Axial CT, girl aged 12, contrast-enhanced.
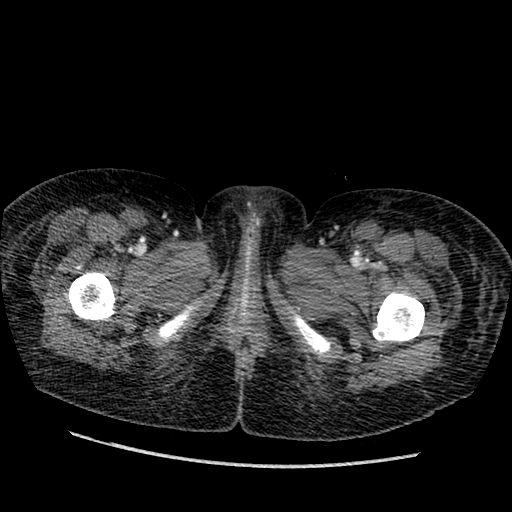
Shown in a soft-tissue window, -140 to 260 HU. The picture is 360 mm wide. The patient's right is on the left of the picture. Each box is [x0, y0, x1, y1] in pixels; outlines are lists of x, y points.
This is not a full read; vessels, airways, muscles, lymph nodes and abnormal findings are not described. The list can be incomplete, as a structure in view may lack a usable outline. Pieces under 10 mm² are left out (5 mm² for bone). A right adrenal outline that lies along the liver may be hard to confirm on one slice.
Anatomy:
Right proximal femur: outline 91,272 101,273 109,282 113,290 114,300 112,309 114,314 111,317 85,320 77,315 72,308 69,297 70,285 79,277. The left proximal femur is at outline 392,293 414,298 419,301 424,308 420,329 411,339 377,340 374,337 373,332 377,323 377,314 385,298. The other bones are at outline 186,311 187,315 186,318 183,320 182,324 167,338 164,338 160,334 161,327 173,320 177,316 184,314; outline 298,317 329,343 328,348 325,351 321,352 318,349 314,350 314,348 308,343 308,341 296,323 296,318. Skin surface at outline 89,168 123,168 161,176 178,184 198,203 231,186 262,185 291,193 309,210 344,192 369,188 414,190 460,206 489,228 511,255 510,295 495,345 479,379 465,397 422,421 388,433 347,441 274,439 239,429 203,433 149,427 92,413 48,395 36,385 22,359 1,295 1,217 8,205 28,189 55,176.